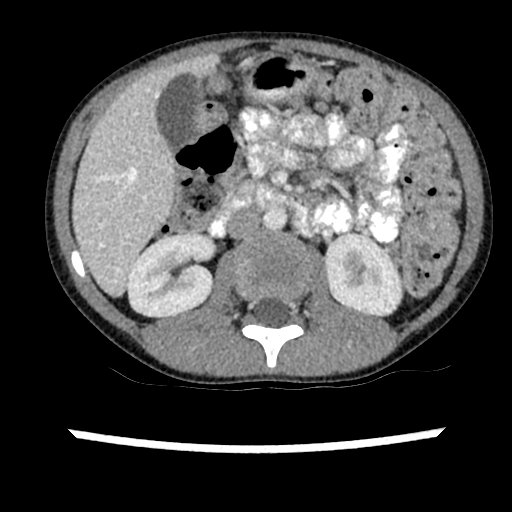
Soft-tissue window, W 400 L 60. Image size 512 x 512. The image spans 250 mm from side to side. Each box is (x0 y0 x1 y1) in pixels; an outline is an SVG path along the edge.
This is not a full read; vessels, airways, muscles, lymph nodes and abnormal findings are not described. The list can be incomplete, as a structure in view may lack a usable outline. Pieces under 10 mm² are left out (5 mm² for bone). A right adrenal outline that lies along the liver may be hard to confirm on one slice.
Transverse CT slice, boy aged 8, contrast-enhanced.
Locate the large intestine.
Outline M222 63L235 65V71L229 74L232 87L223 93L208 95L206 100L219 102L227 111L243 161L236 184L221 200L205 229L155 240L154 234L168 217L176 196L174 156L199 133L196 116V108L201 101L199 81L213 75Z; outline M352 67L375 68L413 92L436 119L449 144L452 174L461 184V205L454 217L458 228L457 245L442 284L423 299L407 292L400 259V232L406 221L407 207L399 173L414 148V136L396 118L385 124L374 138L351 131L345 123L350 111L345 103L339 100L325 102L312 95L319 70H328L336 76L339 70Z.
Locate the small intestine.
Outline M245 107L262 108L282 118L307 111L321 116L338 111L343 114V125L350 133L370 140H375L391 122L397 120L402 123L411 135L413 145L397 170L406 210L397 239L385 243L362 231L336 234L330 227L316 233L311 225L312 204L305 194L328 191L354 206L357 189L353 176L322 166L277 168L266 177L252 176L236 121L237 112Z.
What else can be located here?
- Liver: outline M212 53L218 55L212 73L201 77L192 70L179 71L165 83L157 96L154 123L173 160L174 196L167 215L133 259L123 291L118 296L110 295L91 274L73 229L76 179L88 143L110 104L126 87L166 66Z; (236 50 245 57)
- Right kidney: outline M187 234L208 236L215 244L216 253L207 261H189L171 269L169 273L177 277L190 265L203 266L213 277L209 297L200 305L174 316L149 317L134 310L128 299L127 284L141 254L159 240Z
- Gallbladder: outline M183 72H191L199 85V100L194 108L197 133L175 153H172L158 129L156 119L157 106L160 95L167 84L175 76Z
- Duodenum: outline M247 179L265 181L279 190L294 194L305 200L311 206L309 223L312 236L307 238L296 234L292 229L286 211L277 206L265 211L252 208L240 209L228 220L227 232L223 237L215 238L211 236L208 233V227L213 216L227 196Z
- Stomach: outline M277 54L299 60L314 70L315 81L311 90L303 98L290 102L255 103L248 101L243 94V84L247 73L257 61Z
- Spinal canal: (255 298 287 327)
- Left kidney: outline M346 233H360L370 238L397 269L403 291L401 303L392 314L378 316L357 311L339 303L332 296L327 280L326 252L334 239Z
- Skeleton: (71 251 84 276); outline M250 324L260 325L269 328H281L294 324L299 326L302 329L303 333L297 337L287 340L279 349L275 365L273 367H269L267 364L266 353L263 346L257 340L245 336L242 331L245 326Z
- Outer skin contour: outline M234 31L320 34L387 56L438 87L458 108L479 144L492 201L491 245L481 276L466 301L439 330L406 356L377 373L335 383L213 385L175 379L138 361L101 333L70 300L54 272L45 232L46 184L56 142L72 111L100 81L152 50L197 36Z